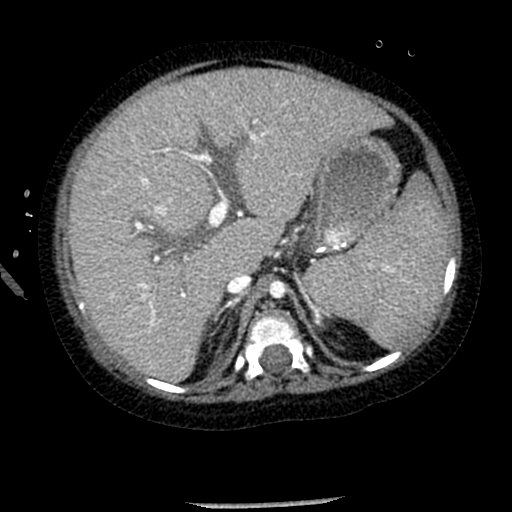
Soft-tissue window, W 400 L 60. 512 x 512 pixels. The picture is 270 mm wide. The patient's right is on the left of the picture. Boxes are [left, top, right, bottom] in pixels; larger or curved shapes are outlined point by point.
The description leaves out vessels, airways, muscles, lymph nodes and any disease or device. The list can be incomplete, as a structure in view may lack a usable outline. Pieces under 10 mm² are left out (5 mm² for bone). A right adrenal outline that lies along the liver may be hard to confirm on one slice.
Axial CT image, male, 2 years old, IV contrast given.
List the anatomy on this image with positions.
- Spinal canal: [260, 346, 291, 371]
- Liver: outline 240,68 278,69 305,76 374,104 394,122 340,141 322,155 298,214 285,222 276,243 253,272 240,273 225,283 218,304 204,322 190,374 179,382 164,381 139,370 108,344 88,312 69,243 73,184 93,142 135,101 178,80
- Spleen: outline 417,170 429,179 448,224 441,302 437,317 427,332 413,344 395,350 379,343 358,324 318,304 308,293 302,276 318,260 352,249 395,205
- Stomach: outline 362,134 382,138 399,162 400,181 395,201 353,245 335,253 318,254 314,246 314,232 323,157 334,146
- Right adrenal gland: outline 238,296 240,297 240,300 236,303 231,313 231,330 229,336 224,344 222,351 215,353 226,330 231,306 228,306 214,322 215,315 225,304
- Left adrenal gland: outline 293,271 297,273 309,299 313,303 331,314 332,317 324,318 320,325 317,325 312,321 311,309 303,298 293,278
- Skeleton: [147, 379, 183, 392]; [236, 356, 243, 369]; outline 264,318 275,319 287,324 293,332 291,337 301,344 301,355 307,365 305,371 299,367 292,367 292,353 286,345 279,342 266,345 262,349 257,359 262,371 253,377 247,375 249,362 246,358 246,349 250,344 255,342 251,339 253,328; [366, 352, 399, 371]; [444, 259, 454, 292]
- Outer skin contour: outline 221,40 275,40 299,44 373,70 414,98 451,147 467,181 477,217 482,262 480,289 473,318 461,345 441,370 415,389 340,417 278,422 237,430 194,430 148,421 110,403 86,382 66,353 48,311 37,254 38,212 54,160 87,109 127,72 174,48